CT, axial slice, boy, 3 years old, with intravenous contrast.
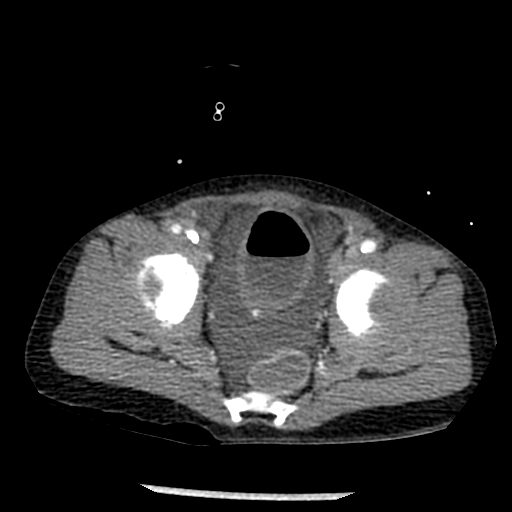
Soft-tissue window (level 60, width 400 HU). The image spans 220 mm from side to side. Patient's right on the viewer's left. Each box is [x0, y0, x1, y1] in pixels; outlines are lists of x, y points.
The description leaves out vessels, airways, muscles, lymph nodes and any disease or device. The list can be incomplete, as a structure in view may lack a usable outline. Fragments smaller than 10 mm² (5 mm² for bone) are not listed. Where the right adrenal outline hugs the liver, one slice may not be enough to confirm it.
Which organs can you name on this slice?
Urinary bladder and rectum.
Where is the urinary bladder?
Outline 269,206 286,209 303,222 313,245 313,268 305,290 295,303 277,313 258,316 250,313 240,299 236,279 237,256 250,220.
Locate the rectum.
At [247, 349, 309, 393].
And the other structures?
Bones: outline 175,253 186,259 196,271 199,279 197,292 189,311 181,321 168,327 162,325 163,322 155,316 154,310 145,304 144,296 153,303 162,289 162,283 153,273 153,268 150,266 146,269 145,260 156,255; outline 251,392 268,395 270,398 266,403 269,407 273,402 279,401 285,404 293,405 296,408 285,417 280,425 276,425 274,423 277,416 271,411 252,408 241,410 238,413 240,420 237,422 233,421 231,418 231,414 224,401 233,398 242,398 249,403 252,400 248,397 245,397 245,395; outline 364,269 379,274 385,281 377,285 367,302 367,311 373,323 365,333 363,332 356,336 348,330 348,327 340,318 337,312 336,299 340,285 352,274
Skin surface: outline 239,174 296,176 350,192 426,233 477,275 491,311 493,346 472,391 446,424 428,433 383,441 317,445 231,444 186,425 147,423 67,405 50,398 37,386 26,362 26,343 50,278 67,251 94,227 125,210 190,184